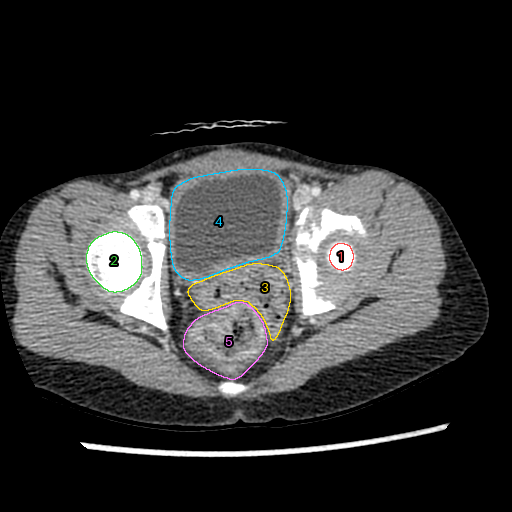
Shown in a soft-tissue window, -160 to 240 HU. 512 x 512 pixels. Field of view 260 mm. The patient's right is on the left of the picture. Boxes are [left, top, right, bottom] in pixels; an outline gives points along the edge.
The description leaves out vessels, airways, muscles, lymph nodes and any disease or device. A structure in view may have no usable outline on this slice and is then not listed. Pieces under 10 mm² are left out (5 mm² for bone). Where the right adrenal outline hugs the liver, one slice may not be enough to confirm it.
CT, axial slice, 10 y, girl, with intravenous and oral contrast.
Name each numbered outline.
1: left femoral head
2: right femoral head
3: large intestine
4: urinary bladder
5: rectum
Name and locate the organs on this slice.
Right femoral head: outline 112,231 125,233 134,240 140,251 142,266 141,274 137,281 127,289 116,292 103,288 92,277 86,263 86,253 90,243 98,236
Urinary bladder: outline 237,169 268,170 283,182 287,211 280,249 269,257 207,277 185,279 175,271 171,259 169,220 172,192 190,178
Rectum: outline 235,302 246,303 259,316 265,328 267,345 258,359 241,376 229,379 194,361 185,352 183,339 187,328 195,319
Large intestine: outline 252,263 278,267 284,273 289,285 288,310 273,340 263,318 247,301 234,300 212,309 201,310 187,292 196,282
Left femoral head: [329, 243, 353, 270]
Other bones: outline 142,205 155,205 163,215 164,236 154,240 165,247 159,284 161,309 166,325 164,329 126,314 120,309 126,297 136,290 142,281 151,274 153,267 152,256 148,248 149,240 140,231 129,214 133,207; [221, 382, 244, 393]; outline 325,209 328,209 341,215 355,216 360,221 361,228 363,231 361,233 353,228 336,228 329,232 319,241 314,251 306,243 298,244 296,238 299,234 299,230 301,229 302,232 307,232 311,236 314,229 318,229 320,227 322,212; [297, 208, 307, 224]; outline 299,260 304,263 313,262 315,264 317,283 312,288 315,293 315,297 317,299 330,302 334,306 332,309 311,315 307,315 303,312 301,282 297,264
Skin surface: outline 234,141 269,143 323,160 383,168 428,191 449,216 485,289 487,321 476,342 452,362 385,397 349,413 311,421 275,421 220,429 151,425 87,409 39,386 20,354 1,300 1,227 27,200 67,180 131,170 189,146